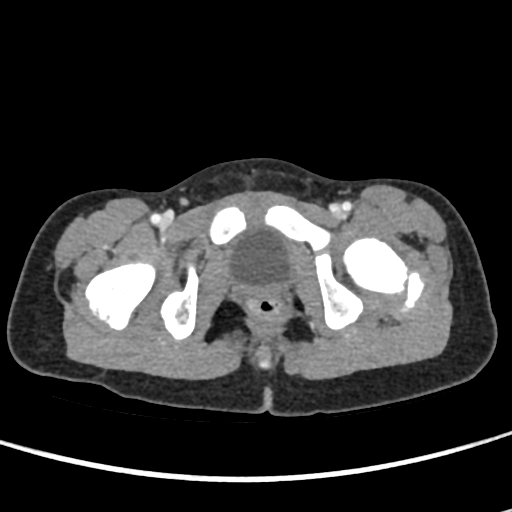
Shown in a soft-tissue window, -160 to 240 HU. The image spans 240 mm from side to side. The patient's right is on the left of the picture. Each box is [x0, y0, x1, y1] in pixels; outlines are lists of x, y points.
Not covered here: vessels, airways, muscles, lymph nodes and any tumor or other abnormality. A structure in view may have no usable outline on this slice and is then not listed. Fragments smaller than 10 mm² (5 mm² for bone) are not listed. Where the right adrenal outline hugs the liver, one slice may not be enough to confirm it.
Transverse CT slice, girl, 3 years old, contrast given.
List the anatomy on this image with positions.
Right proximal femur at outline 140,262 149,263 155,267 156,276 153,286 134,308 129,324 124,329 116,330 90,312 85,299 86,285 94,276 106,270. Urinary bladder at outline 262,228 279,230 286,237 296,264 293,278 270,287 239,285 230,278 227,270 228,246 242,232. Rectum: [246, 298, 287, 330]. Left proximal femur at outline 362,237 376,237 385,241 410,269 417,270 421,274 425,286 412,310 403,313 399,310 407,295 405,289 399,294 373,292 359,287 350,278 342,260 342,253 349,243. Other bones: outline 190,267 193,268 198,279 194,327 187,336 181,339 176,339 166,328 161,314 161,309 163,303 170,294 174,292 181,292 185,288; [210, 207, 245, 244]; outline 274,206 286,206 296,211 309,222 327,232 329,234 328,242 322,248 315,250 307,240 301,241 291,238 275,226 267,223 265,218 266,214 268,210; outline 325,253 330,258 331,272 334,279 362,303 362,310 358,316 352,322 338,329 331,328 325,321 323,298 316,271 315,259 317,256. The outer skin contour is at outline 247,158 278,159 339,179 409,180 428,186 446,198 473,239 495,319 495,346 482,370 457,389 411,403 348,415 288,419 155,405 94,385 38,375 15,359 5,334 12,297 34,238 60,205 80,194 101,189 166,188 215,164.